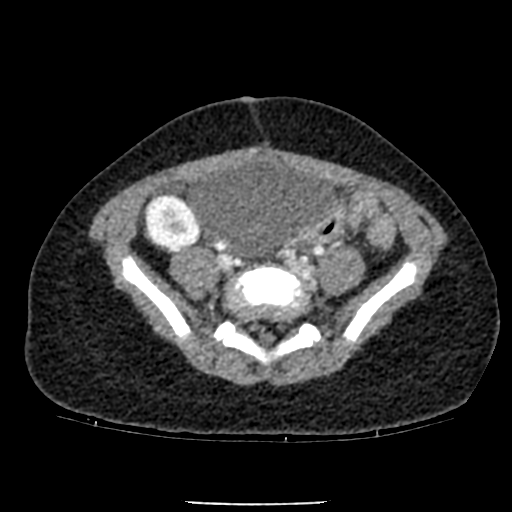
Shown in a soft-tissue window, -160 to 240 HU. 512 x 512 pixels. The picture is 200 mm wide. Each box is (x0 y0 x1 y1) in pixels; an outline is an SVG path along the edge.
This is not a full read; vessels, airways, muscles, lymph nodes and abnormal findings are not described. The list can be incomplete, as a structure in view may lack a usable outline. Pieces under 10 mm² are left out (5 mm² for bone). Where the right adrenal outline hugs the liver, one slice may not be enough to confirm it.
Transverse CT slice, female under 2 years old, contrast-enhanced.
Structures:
[{"structure": "right kidney", "location": ["(145 195 199 251)"]},
{"structure": "urinary bladder", "location": ["outline M260 159L280 161L331 182L340 191L342 201L276 252L256 259L229 254L223 241L208 243L188 203L186 190L233 165Z"]},
{"structure": "large intestine", "location": ["outline M354 190L366 191L378 196L399 228L395 240L387 251H380L374 247L366 236L355 228L345 231L329 242L316 243L305 249L293 247L299 238L322 220L348 206L350 194Z"]},
{"structure": "bones", "location": ["outline M127 258H130L141 272L172 302L188 327L186 334L179 335L176 333L160 309L145 293L124 276L123 262Z", "outline M224 323H230L237 332L252 341L262 350L266 358L264 360L259 359L240 349L228 346L219 340L215 336V333L219 326Z", "(242 268 295 303)", "outline M306 324L313 326L317 330L319 334L317 340L306 347H301L286 353L278 354L276 352L279 346L292 338L301 327Z", "outline M408 263L412 264L415 268L413 280L387 299L372 314L356 338L349 339L346 336L345 332L358 310L384 287L404 265Z"]},
{"structure": "skin surface", "location": ["outline M256 96L314 100L362 120L420 166L448 194L472 227L495 282L499 323L493 348L481 375L467 397L450 411L401 427L352 435L187 434L122 425L80 415L55 403L34 381L24 349L29 280L38 251L65 205L96 174L173 118L213 102Z"]}]